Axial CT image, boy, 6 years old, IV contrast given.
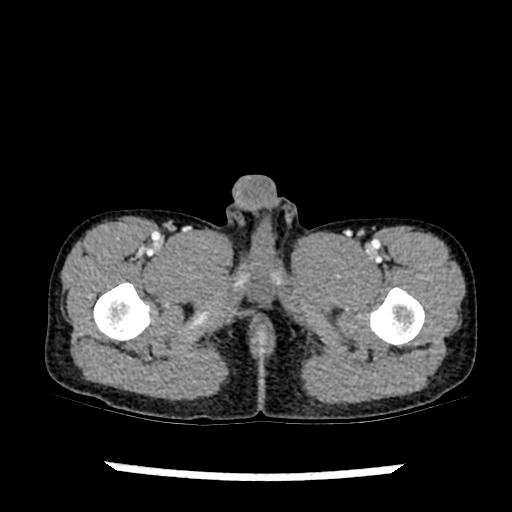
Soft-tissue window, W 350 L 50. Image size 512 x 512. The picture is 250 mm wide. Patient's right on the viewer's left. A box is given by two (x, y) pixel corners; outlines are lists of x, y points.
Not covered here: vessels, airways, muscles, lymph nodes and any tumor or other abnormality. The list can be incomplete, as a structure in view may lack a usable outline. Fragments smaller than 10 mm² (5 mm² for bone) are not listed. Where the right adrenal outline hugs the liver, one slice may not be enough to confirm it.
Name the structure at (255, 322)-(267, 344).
Rectum.
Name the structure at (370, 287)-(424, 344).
Left proximal femur.
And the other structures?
Right proximal femur: (93, 283)-(149, 339)
Outer skin contour: outline (247, 176) (262, 176) (272, 182) (301, 218) (310, 224) (359, 218) (406, 218) (433, 224) (453, 236) (469, 260) (475, 284) (477, 341) (473, 364) (466, 377) (448, 393) (420, 407) (377, 417) (336, 421) (267, 417) (230, 422) (167, 421) (125, 413) (62, 387) (46, 365) (45, 340) (50, 278) (58, 253) (69, 235) (86, 220) (116, 210) (166, 210) (215, 220) (224, 213) (235, 185)